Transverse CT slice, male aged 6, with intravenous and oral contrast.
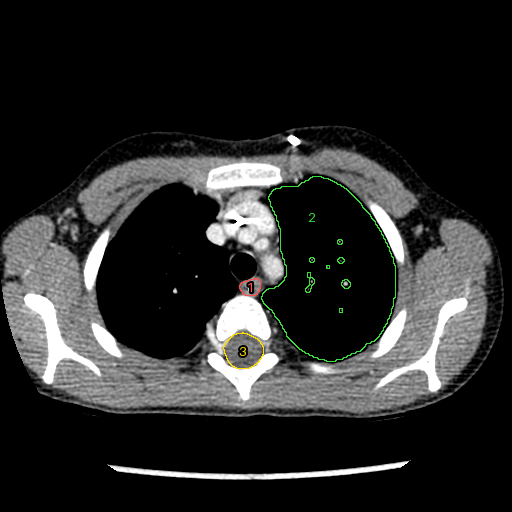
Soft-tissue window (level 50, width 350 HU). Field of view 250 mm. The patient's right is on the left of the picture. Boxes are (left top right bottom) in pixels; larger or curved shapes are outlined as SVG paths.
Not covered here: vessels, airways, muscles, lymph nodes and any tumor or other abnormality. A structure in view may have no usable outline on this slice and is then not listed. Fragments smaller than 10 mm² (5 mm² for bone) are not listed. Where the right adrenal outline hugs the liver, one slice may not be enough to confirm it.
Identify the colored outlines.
1: esophagus
2: left lung
3: vertebral canal
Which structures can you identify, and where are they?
Vertebral canal: (223 332 263 368)
Right lung: outline M167 186H180L195 198L209 200L217 207L203 233L209 243L225 251L235 291L205 321L199 338L192 346L178 355L156 357L120 340L108 326L98 300V274L110 243L128 219L153 194Z
Left lung: outline M312 176L340 184L361 203L381 231L395 265V297L383 330L360 351L335 361L318 359L299 349L261 299L266 289L277 286L286 275L280 251V229L268 196L275 188L297 186Z
Esophagus: (239 278 260 295)
Bone: outline M29 293L40 295L51 302L55 310L56 323L63 342L73 352L93 363L98 368L99 373H96L88 366L77 360L63 357L55 365L52 381L47 383L44 380L42 377L48 364V344L45 324L41 316L25 304L24 297Z; outline M106 233L107 241L103 254L93 281L91 285L88 287L86 285L84 278L85 265L94 245L101 236Z; outline M93 324H97L112 336L114 344L120 353L118 356L112 355L101 346L94 335L92 329Z; (206 163 281 188); outline M211 353H216L228 366L239 370L248 369L256 366L261 357L267 353L274 354L277 358V361L254 381L250 386L249 396L247 399H243L240 396V393L235 385L220 371L210 364L208 361V356Z; (216 296 270 340); outline M372 206L380 208L387 215L397 230L403 248V257L401 259L398 258L393 251L386 235L371 210Z; outline M402 311L405 312V318L403 327L398 338L392 347L385 353L380 356H375L374 354L380 347L382 337L386 329Z; outline M458 298H465L467 301L466 306L461 311L456 312L448 318L444 324L442 333L438 338L439 341L435 351L434 368L435 374L440 382L439 387L434 391L430 390L428 384V375L421 368L408 369L383 385H379L381 379L390 372L415 363L427 353L435 335L436 327L438 324V316L441 308L447 301Z
Body surface (skin): outline M312 125L348 126L381 139L432 188L479 221L495 243L503 279L501 322L485 360L461 388L442 401L407 415L377 421H350L270 416L238 419L128 417L56 401L37 387L20 355L1 303L0 239L3 228L61 190L103 150L129 136L150 131H181L242 139Z